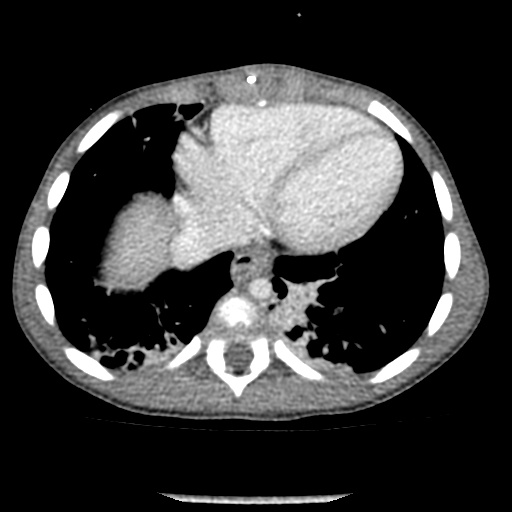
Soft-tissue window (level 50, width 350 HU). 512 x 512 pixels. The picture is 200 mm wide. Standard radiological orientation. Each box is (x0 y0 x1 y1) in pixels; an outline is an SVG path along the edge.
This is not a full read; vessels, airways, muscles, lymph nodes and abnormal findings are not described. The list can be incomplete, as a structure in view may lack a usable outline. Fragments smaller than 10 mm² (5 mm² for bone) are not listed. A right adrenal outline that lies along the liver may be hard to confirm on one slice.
CT, axial slice, 3-year-old male, with intravenous and oral contrast.
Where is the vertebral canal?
At (223 342 252 369).
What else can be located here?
- Right lung: outline M166 104L174 106L170 116L181 124L169 155L171 189L165 192L142 187L128 194L112 213L97 242L88 276L93 287L110 300H139L169 273L189 274L217 256L228 254L227 272L231 285L214 301L204 325L188 341L164 326L161 316L168 308L164 300L149 303L162 330L161 341L148 346L138 340L120 346L113 343L112 335L100 340L89 330L87 346L80 348L60 327L46 277L54 216L72 173L84 155L119 122L128 118L135 127L139 111Z; area 31.0 cm²
- Left lung: outline M400 140L413 151L433 188L443 237L441 285L427 322L412 342L377 367L357 369L347 359L336 357L333 346L336 344L344 354L350 346L363 350V345L344 336L341 329L332 333L324 331V318L343 315L346 306L342 303L326 304L320 297L323 287L342 277L339 272L346 265L343 260L345 250L377 224L400 193L406 173Z; area 22.7 cm²
- Heart: outline M251 98L347 105L377 118L390 130L402 157L401 181L390 204L361 236L327 253L312 255L288 251L263 241L242 247L218 245L200 239L185 226L173 203L176 186L173 157L184 128L211 104Z; area 45.5 cm²
- Esophagus: (231 248 268 283); area 1.7 cm²
- Liver: outline M146 192L162 197L179 222L168 243L169 263L139 290L108 289L100 280L106 240L123 206L134 196Z; area 8.5 cm²
- Bone: (32 227 49 266); (36 285 53 323); (47 172 68 208); outline M69 348H73L94 359L111 375L112 378L105 380L101 379L80 369L67 356L66 350Z; outline M112 113H115L117 117L108 128L90 146L82 151H79L78 148L80 143L86 134L100 120Z; (169 337 200 367); outline M260 338H264L267 341L269 358L268 364L244 386L239 395H236L230 386L213 370L208 363L207 350L209 344L212 340H222L224 342L222 353L225 365L224 371L234 377H241L248 375L251 372L250 365L254 358V352L251 343Z; (220 298 250 325); outline M278 340H281L284 345L297 358L317 372L321 377L319 379H311L295 371L277 355L274 348V344Z; outline M373 101H377L380 103L396 117L407 130L410 136V140L399 134L383 120L368 111V107Z; (371 349 418 382); (429 294 452 334); (433 172 452 219); (444 233 460 277)
- Body surface (skin): outline M248 64L293 65L361 82L391 97L417 121L445 162L479 242L488 274L484 311L466 342L436 370L395 397L355 413L285 423H260L188 421L125 411L63 378L40 356L24 334L12 296L13 265L22 224L58 149L103 105L145 86Z